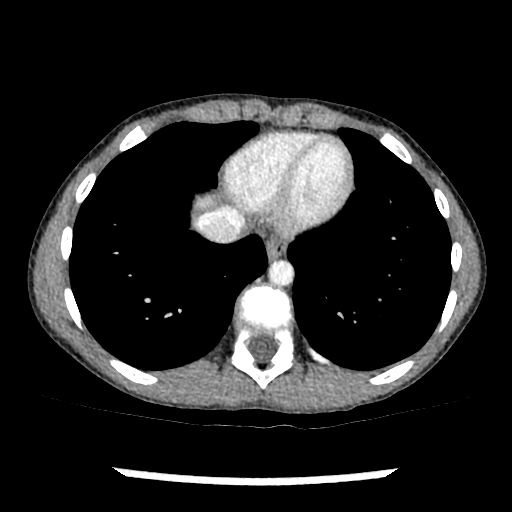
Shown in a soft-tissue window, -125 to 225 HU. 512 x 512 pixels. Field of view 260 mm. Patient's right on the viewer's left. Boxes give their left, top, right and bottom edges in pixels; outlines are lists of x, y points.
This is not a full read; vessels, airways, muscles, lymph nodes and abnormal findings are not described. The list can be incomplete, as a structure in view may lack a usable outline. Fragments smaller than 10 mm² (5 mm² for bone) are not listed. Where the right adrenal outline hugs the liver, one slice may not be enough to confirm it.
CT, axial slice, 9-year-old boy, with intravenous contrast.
Structures:
Right lung at outline (242, 121) (254, 122) (257, 130) (222, 160) (215, 172) (214, 185) (206, 185) (191, 193) (186, 229) (213, 244) (233, 244) (250, 236) (260, 238) (267, 259) (265, 270) (236, 295) (227, 327) (206, 353) (164, 369) (133, 365) (111, 353) (98, 341) (86, 326) (76, 302) (70, 281) (70, 255) (80, 208) (102, 171) (117, 156) (155, 132) (177, 122) (229, 124); 82.5 cm². Liver at outline (214, 191) (217, 191) (222, 195) (224, 203) (210, 211) (202, 213) (197, 218) (195, 227) (192, 223) (192, 214) (195, 199) (199, 196); 1.5 cm². Heart at outline (280, 130) (331, 134) (345, 145) (352, 160) (351, 186) (340, 208) (326, 221) (297, 233) (278, 233) (257, 225) (232, 205) (219, 182) (222, 165) (242, 146) (258, 136); 27.9 cm². The spinal canal is at outline (258, 336) (268, 336) (272, 338) (277, 346) (275, 354) (266, 361) (260, 361) (254, 358) (248, 350) (250, 341). Esophagus at left=266, top=236, right=286, bottom=259. Left lung at outline (342, 128) (358, 130) (374, 138) (423, 179) (447, 227) (451, 243) (449, 288) (431, 334) (416, 351) (372, 369) (347, 367) (319, 353) (302, 332) (294, 308) (296, 270) (288, 258) (288, 249) (292, 244) (326, 232) (356, 191) (354, 158) (340, 136); 65.5 cm². Bones at left=61, top=227, right=71, bottom=258; left=64, top=289, right=80, bottom=325; left=76, top=174, right=95, bottom=201; outline (113, 360) (122, 362) (141, 372) (153, 376) (155, 378) (155, 381) (149, 384) (137, 383) (132, 381) (121, 374) (111, 364); left=120, top=126, right=145, bottom=149; outline (281, 330) (286, 330) (291, 338) (291, 365) (270, 380) (265, 387) (261, 387) (249, 374) (236, 367) (232, 362) (236, 342) (242, 331) (246, 331) (248, 333) (248, 336) (243, 343) (253, 358) (257, 368) (260, 371) (264, 371) (268, 367) (280, 346) (281, 342) (276, 337) (276, 333); outline (260, 286) (268, 286) (272, 289) (279, 290) (287, 297) (290, 317) (285, 325) (281, 324) (277, 327) (267, 327) (261, 323) (253, 323) (244, 317) (244, 309) (242, 306) (242, 299) (244, 295) (252, 288); left=313, top=353, right=324, bottom=361; outline (408, 361) (412, 363) (410, 368) (404, 374) (393, 381) (381, 384) (375, 384) (371, 382) (372, 378) (395, 366); outline (385, 134) (389, 134) (394, 137) (406, 149) (411, 158) (409, 162) (399, 157) (382, 143) (381, 139); left=434, top=190, right=449, bottom=217; left=440, top=291, right=456, bottom=329; left=452, top=243, right=461, bottom=270. Skin surface: outline (220, 93) (311, 98) (380, 116) (402, 129) (423, 149) (463, 200) (484, 249) (486, 274) (483, 292) (473, 315) (456, 340) (427, 372) (407, 387) (381, 401) (332, 413) (296, 415) (261, 410) (208, 411) (167, 407) (133, 397) (98, 377) (60, 347) (38, 321) (28, 292) (30, 251) (46, 209) (70, 172) (112, 129) (133, 114) (165, 102).